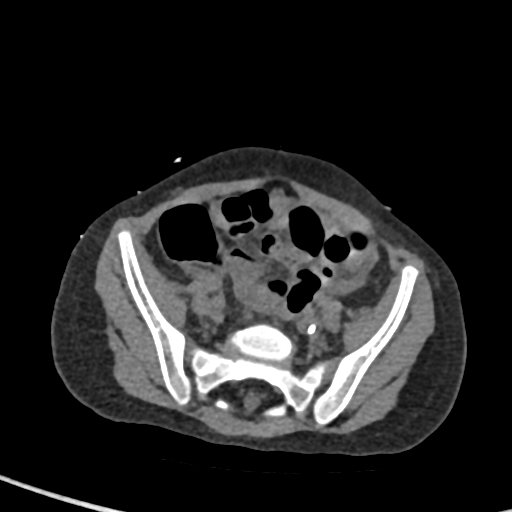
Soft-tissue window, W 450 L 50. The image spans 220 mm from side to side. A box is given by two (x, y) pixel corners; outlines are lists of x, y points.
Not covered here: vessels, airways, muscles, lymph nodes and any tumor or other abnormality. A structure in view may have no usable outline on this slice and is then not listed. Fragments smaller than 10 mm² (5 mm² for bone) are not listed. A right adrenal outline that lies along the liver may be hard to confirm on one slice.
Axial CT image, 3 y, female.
Structures:
- Small intestine: outline (255, 188) (307, 200) (370, 235) (379, 250) (379, 260) (368, 278) (347, 295) (330, 295) (324, 289) (322, 277) (308, 266) (290, 270) (273, 257) (263, 257) (266, 271) (262, 277) (256, 278) (243, 265) (230, 262) (209, 201) (216, 196)
- Large intestine: outline (186, 203) (201, 204) (207, 209) (226, 261) (242, 267) (255, 280) (287, 280) (293, 271) (303, 268) (317, 274) (322, 284) (307, 310) (294, 320) (272, 317) (248, 309) (235, 300) (229, 273) (222, 279) (188, 277) (178, 263) (169, 259) (157, 231) (157, 221) (163, 211)
- Skeleton: outline (123, 231) (130, 235) (141, 276) (154, 303) (165, 320) (184, 337) (182, 368) (189, 383) (188, 399) (185, 403) (180, 403) (166, 385) (152, 333) (128, 285) (118, 237); outline (197, 350) (233, 362) (241, 359) (285, 370) (298, 380) (302, 380) (311, 370) (320, 366) (323, 367) (323, 371) (310, 399) (302, 410) (297, 411) (293, 405) (288, 403) (285, 394) (279, 387) (263, 378) (253, 376) (242, 379) (227, 379) (207, 391) (201, 392) (198, 389) (196, 380) (198, 375) (193, 365); (218, 402)-(225, 407); (232, 325)-(291, 359); (266, 407)-(283, 415); outline (406, 266) (416, 269) (417, 274) (405, 311) (397, 327) (364, 372) (344, 408) (327, 422) (319, 423) (315, 414) (316, 402) (331, 385) (340, 362) (367, 343) (386, 321) (398, 293) (402, 271)
- Outer skin contour: outline (240, 147) (294, 152) (342, 168) (425, 240) (449, 268) (463, 311) (465, 366) (448, 414) (432, 433) (416, 445) (391, 454) (348, 456) (263, 451) (217, 444) (159, 427) (104, 417) (80, 402) (62, 381) (52, 354) (51, 320) (66, 264) (82, 234) (100, 215) (122, 200) (195, 161)